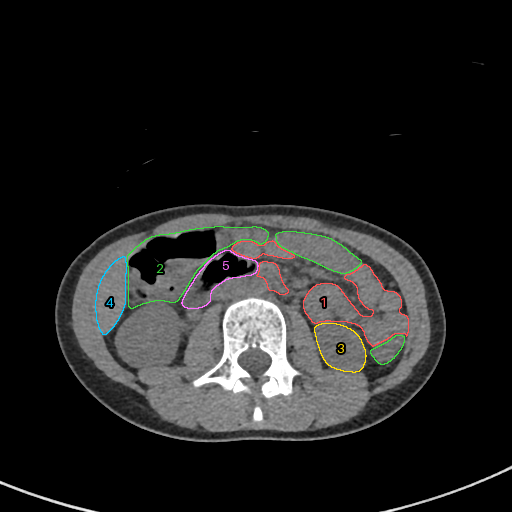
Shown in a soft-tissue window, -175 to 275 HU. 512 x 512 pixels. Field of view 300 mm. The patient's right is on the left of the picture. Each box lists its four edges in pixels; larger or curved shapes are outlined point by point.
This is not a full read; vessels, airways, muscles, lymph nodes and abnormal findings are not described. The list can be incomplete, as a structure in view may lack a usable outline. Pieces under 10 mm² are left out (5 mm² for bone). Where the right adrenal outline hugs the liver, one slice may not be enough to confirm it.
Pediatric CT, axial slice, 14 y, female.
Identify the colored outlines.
1: small intestine
2: large intestine
3: left kidney
4: liver
5: duodenum
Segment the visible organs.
[{"structure": "liver", "location": ["left=95, top=256, right=126, bottom=334"]},
{"structure": "right kidney", "location": ["outline (158, 302) (172, 307) (180, 319) (181, 336) (177, 351) (168, 364) (146, 367) (129, 365) (120, 357) (114, 344) (116, 332) (135, 310)"]},
{"structure": "large intestine", "location": ["outline (214, 226) (256, 226) (265, 229) (268, 236) (261, 244) (241, 239) (218, 250) (196, 271) (177, 301) (155, 300) (133, 308) (128, 306) (127, 255) (136, 246) (151, 236)", "outline (282, 231) (311, 233) (331, 238) (360, 259) (361, 263) (356, 268) (346, 273) (328, 269) (281, 247) (276, 241) (275, 234)", "outline (395, 335) (404, 336) (404, 342) (401, 349) (394, 358) (387, 363) (378, 363) (371, 355) (370, 350) (386, 342)"]},
{"structure": "duodenum", "location": ["outline (224, 250) (230, 250) (239, 256) (255, 260) (258, 265) (256, 272) (251, 275) (226, 279) (211, 291) (210, 301) (202, 307) (184, 307) (181, 303) (182, 299) (196, 275) (211, 258)"]},
{"structure": "small intestine", "location": ["left=231, top=240, right=294, bottom=258", "outline (262, 261) (273, 262) (277, 265) (281, 279) (288, 289) (287, 293) (279, 294) (273, 290) (269, 290) (265, 280) (262, 277) (256, 275) (259, 270) (259, 263)", "outline (363, 264) (370, 267) (385, 290) (394, 291) (400, 296) (399, 311) (408, 318) (406, 336) (404, 333) (395, 333) (372, 346) (362, 329) (354, 323) (329, 320) (314, 323) (305, 313) (303, 300) (308, 291) (316, 284) (332, 283) (341, 289) (361, 315) (370, 316) (373, 311) (359, 300) (356, 286) (344, 278) (346, 274)"]},
{"structure": "left kidney", "location": ["left=314, top=323, right=366, bottom=372"]},
{"structure": "skeleton", "location": ["outline (251, 298) (272, 303) (283, 317) (286, 360) (297, 372) (291, 379) (291, 391) (286, 395) (264, 395) (262, 386) (270, 380) (265, 373) (272, 358) (259, 345) (248, 346) (237, 357) (238, 365) (249, 375) (238, 379) (247, 389) (234, 392) (217, 382) (196, 386) (194, 382) (215, 367) (222, 358) (222, 322) (226, 311) (233, 304)", "left=254, top=407, right=261, bottom=420"]},
{"structure": "outer skin contour", "location": ["outline (191, 204) (289, 204) (321, 208) (365, 220) (402, 239) (428, 267) (443, 305) (443, 348) (427, 381) (402, 407) (382, 421) (346, 435) (307, 441) (177, 439) (143, 429) (107, 408) (79, 381) (60, 347) (55, 304) (62, 279) (73, 261) (112, 228) (156, 210)"]}]